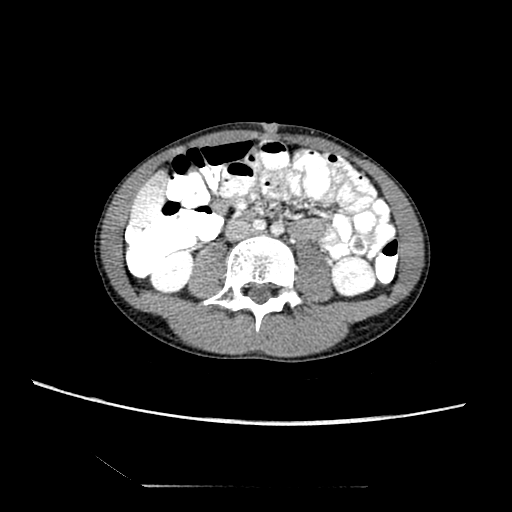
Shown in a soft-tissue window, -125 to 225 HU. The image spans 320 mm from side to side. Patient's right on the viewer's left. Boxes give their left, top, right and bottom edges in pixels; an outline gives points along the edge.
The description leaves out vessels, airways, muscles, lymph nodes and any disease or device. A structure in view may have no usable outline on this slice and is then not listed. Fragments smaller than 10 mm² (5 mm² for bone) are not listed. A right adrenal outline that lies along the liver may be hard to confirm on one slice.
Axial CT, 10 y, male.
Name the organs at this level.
Large intestine, liver, right kidney, small intestine and left kidney.
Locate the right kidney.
Outline (177, 251) (186, 251) (191, 255) (193, 263) (190, 275) (184, 285) (179, 289) (172, 292) (160, 291) (151, 283) (150, 275) (155, 267) (166, 256).
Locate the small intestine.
Outline (267, 139) (283, 142) (290, 152) (306, 147) (342, 156) (373, 184) (389, 208) (396, 232) (382, 242) (372, 259) (349, 253) (333, 260) (316, 243) (288, 234) (290, 222) (331, 218) (341, 209) (339, 206) (308, 197) (287, 200) (259, 197) (243, 208) (230, 208) (225, 215) (213, 207) (212, 202) (221, 188) (223, 168) (243, 162) (260, 141).
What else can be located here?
Large intestine: outline (241, 139) (254, 139) (255, 143) (245, 157) (222, 166) (218, 191) (210, 202) (211, 208) (224, 217) (216, 238) (200, 240) (191, 247) (168, 252) (143, 277) (132, 274) (126, 265) (124, 232) (127, 226) (135, 233) (141, 232) (161, 211) (168, 192) (164, 161) (192, 146); outline (395, 236) (397, 237) (399, 242) (399, 255) (397, 260) (396, 273) (389, 284) (383, 285) (380, 283) (376, 275) (375, 260) (378, 252) (384, 244)
Liver: outline (162, 171) (165, 172) (166, 188) (161, 206) (153, 219) (145, 227) (136, 231) (130, 223) (130, 209) (132, 201) (145, 182) (154, 174) (158, 174)
Left kidney: outline (348, 256) (356, 256) (365, 260) (371, 266) (376, 278) (374, 284) (369, 289) (354, 295) (345, 296) (336, 290) (332, 281) (331, 273) (334, 264)
Skeleton: outline (257, 236) (278, 240) (289, 249) (295, 266) (294, 279) (291, 287) (271, 281) (261, 283) (248, 281) (239, 288) (240, 293) (260, 305) (270, 298) (291, 291) (300, 301) (293, 306) (286, 301) (279, 311) (264, 314) (256, 330) (256, 317) (250, 308) (234, 310) (218, 303) (204, 304) (204, 302) (223, 289) (228, 270) (227, 261) (232, 250) (244, 240)
Outer skin contour: outline (234, 122) (291, 124) (327, 132) (376, 161) (411, 197) (427, 230) (429, 269) (414, 304) (385, 333) (356, 349) (313, 361) (286, 363) (264, 359) (217, 359) (192, 355) (156, 339) (133, 323) (112, 301) (96, 266) (94, 237) (104, 205) (114, 188) (136, 165) (159, 149) (205, 128)